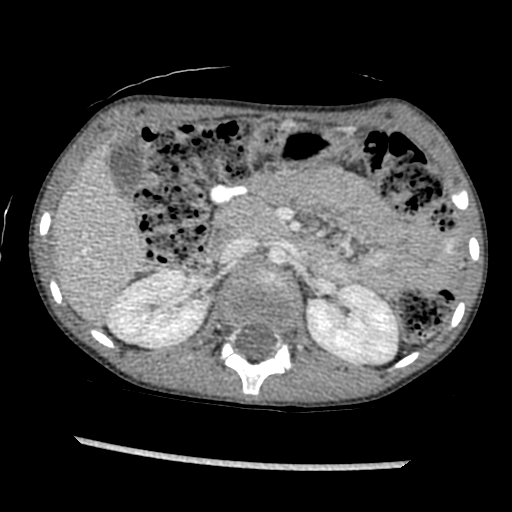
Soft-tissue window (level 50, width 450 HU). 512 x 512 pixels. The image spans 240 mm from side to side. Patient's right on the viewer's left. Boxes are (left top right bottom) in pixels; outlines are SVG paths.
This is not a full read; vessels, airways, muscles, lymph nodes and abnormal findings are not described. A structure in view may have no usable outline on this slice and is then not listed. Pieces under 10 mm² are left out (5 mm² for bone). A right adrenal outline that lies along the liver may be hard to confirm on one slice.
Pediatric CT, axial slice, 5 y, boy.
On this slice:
| Organ or tissue | Where |
|---|---|
| Liver | outline M108 133H115L118 142L106 152L107 169L131 206L139 230L141 256L135 274L98 324L80 316L66 297L58 272L53 228L56 211L67 186L89 153Z |
| Right kidney | outline M164 271L184 273L201 284L206 308L202 322L188 338L174 345L151 347L120 339L107 324L112 305L138 280Z |
| Gallbladder | (110 146 142 185) |
| Large intestine | outline M232 114L302 116L314 118L321 125L297 127L284 133L277 145L280 161L254 181L216 182L211 186L208 196L216 207V213L209 231L207 255L218 263L213 277L205 280L173 269L140 272L143 241L130 198L132 189L144 178L137 145L140 125L151 120H195Z; outline M350 124L389 126L428 149L443 169L459 214V225L445 231L415 221L394 208L367 183L333 163L340 146L336 130Z; outline M436 288L450 290L456 296L455 305L447 322L440 331L424 342L410 343L403 340L399 333L394 312L397 302L409 290Z |
| Duodenum | outline M229 219H258L277 224L315 240L320 244L321 251L316 255H312L295 243L283 238L271 235L243 234L229 237L225 241L224 248L220 254L216 257H211L209 254V245L212 226L216 222Z |
| Small intestine | outline M322 161L330 162L365 184L409 220L438 232L458 233L463 255L456 287L409 288L397 300L390 301L376 290L360 284L332 283L311 272L313 261L323 253L325 246L301 223L292 208L273 206L252 195H238L225 205H216L211 199L216 185H250L277 166L294 167Z |
| Spinal canal | (237 323 275 359) |
| Stomach | (279 129 338 164) |
| Left kidney | outline M350 285L379 295L393 314L397 347L395 354L383 363L361 364L349 361L323 349L310 334L306 322L309 298L316 295L333 297Z |
| Bones | (39 212 50 234); (50 281 61 303); (91 330 113 347); outline M226 344H229L234 353L251 365L259 364L274 357L277 351L283 345H285L289 355L290 366L285 368L282 373L268 375L259 386L256 394L245 393L243 391V384L239 374L228 366L225 363V359L222 357V350Z; (395 352 418 367); (451 302 464 326); (453 191 468 209); (469 237 479 260) |
| Skin surface | outline M136 93L296 105L349 104L391 97L408 101L423 110L441 128L461 160L479 198L487 232L485 284L476 313L461 340L438 363L396 391L373 401L334 408L250 409L195 401L134 385L94 360L60 329L42 301L30 266V219L49 170L75 134L104 105Z |